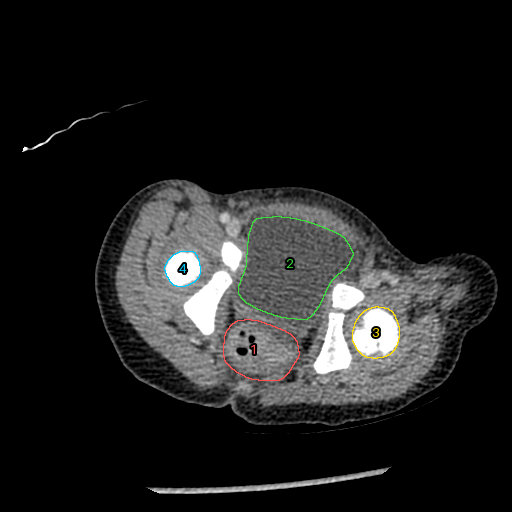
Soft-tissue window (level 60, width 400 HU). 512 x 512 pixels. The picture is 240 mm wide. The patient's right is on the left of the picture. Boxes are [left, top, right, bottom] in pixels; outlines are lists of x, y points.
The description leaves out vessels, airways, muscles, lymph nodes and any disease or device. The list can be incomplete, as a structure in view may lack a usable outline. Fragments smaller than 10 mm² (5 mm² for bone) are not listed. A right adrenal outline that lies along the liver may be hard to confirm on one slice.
Axial CT image, 2-year-old girl, with intravenous and oral contrast.
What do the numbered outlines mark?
1: rectum
2: bladder
3: upper left femur
4: upper right femur
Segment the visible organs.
Upper right femur: [164, 251, 200, 286]
Rectum: outline 244,319 258,320 285,330 297,341 298,358 283,378 279,380 251,379 236,372 225,362 223,356 225,332 232,323
Bladder: outline 272,216 305,220 332,230 345,238 353,252 347,267 331,281 319,306 307,319 267,313 246,303 238,294 252,222 256,218
Upper left femur: [352, 306, 399, 358]
Remaining bones: outline 222,270 229,274 231,283 225,289 217,303 213,322 213,331 209,334 205,334 186,314 183,305 206,285 217,271; [221, 242, 241, 270]; outline 331,312 342,313 344,315 341,332 351,355 351,359 349,365 346,368 336,369 325,373 318,373 313,365 320,354 325,341 324,338 326,336 329,321 328,316; [332, 283, 363, 309]
Body surface (skin): outline 170,179 186,180 221,192 295,186 331,194 361,211 401,251 413,258 430,259 466,253 484,261 496,281 494,303 466,338 444,382 420,399 383,417 336,426 257,425 225,409 176,399 142,382 123,364 104,327 95,290 100,247 119,210 143,188